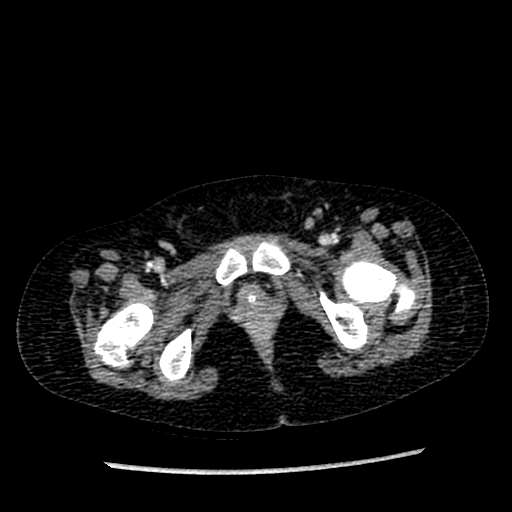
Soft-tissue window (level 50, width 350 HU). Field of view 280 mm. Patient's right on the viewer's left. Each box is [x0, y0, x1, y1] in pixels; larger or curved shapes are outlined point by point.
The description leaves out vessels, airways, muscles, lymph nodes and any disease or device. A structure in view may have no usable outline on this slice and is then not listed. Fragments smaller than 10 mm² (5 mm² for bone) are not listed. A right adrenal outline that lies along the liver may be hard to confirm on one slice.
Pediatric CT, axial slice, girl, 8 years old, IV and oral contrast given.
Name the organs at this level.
Right proximal femur, rectum and left proximal femur.
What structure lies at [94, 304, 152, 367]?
Right proximal femur.
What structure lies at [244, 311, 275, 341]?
Rectum.
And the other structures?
- Left proximal femur: [343, 262, 396, 301]; [395, 285, 413, 313]
- Other bones: [160, 329, 191, 379]; [216, 249, 246, 284]; [252, 243, 288, 274]; outline 322,294 335,304 350,303 356,306 362,313 363,322 367,328 367,332 365,342 359,347 349,348 340,341 321,304 320,296
- Skin surface: outline 264,174 394,188 419,195 442,208 468,238 486,281 488,324 476,353 437,383 378,409 328,423 253,433 192,431 132,419 59,397 32,376 20,354 16,321 26,283 50,249 74,234 131,216 185,188 227,178